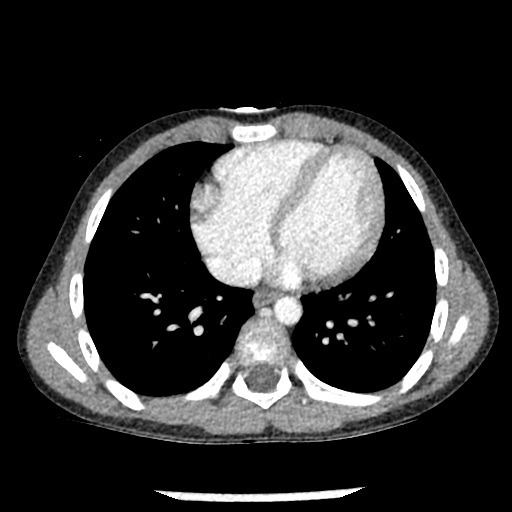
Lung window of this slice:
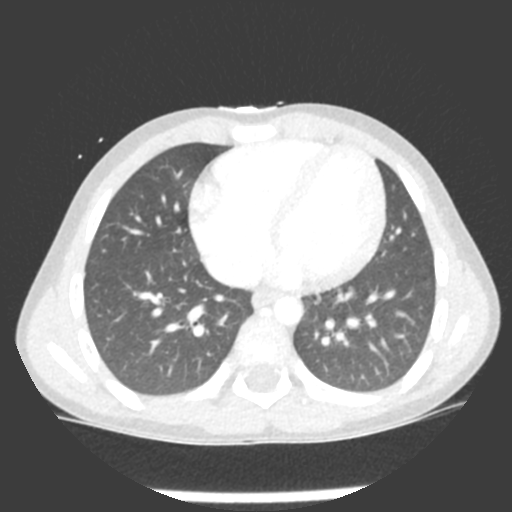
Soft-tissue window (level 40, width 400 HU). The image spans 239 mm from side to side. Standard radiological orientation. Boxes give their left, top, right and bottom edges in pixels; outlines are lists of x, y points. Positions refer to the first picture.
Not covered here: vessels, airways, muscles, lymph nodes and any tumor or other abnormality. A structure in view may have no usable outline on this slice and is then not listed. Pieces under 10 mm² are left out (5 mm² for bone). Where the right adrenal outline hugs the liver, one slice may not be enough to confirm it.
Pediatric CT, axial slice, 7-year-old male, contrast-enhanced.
Anatomy:
- Spinal canal: outline (259, 366) (271, 366) (279, 372) (279, 375) (275, 383) (268, 389) (254, 389) (250, 387) (245, 380) (245, 371) (250, 367)
- Right lung: outline (191, 142) (218, 144) (226, 146) (227, 150) (213, 158) (193, 182) (187, 204) (189, 233) (207, 273) (224, 286) (248, 290) (253, 310) (239, 326) (229, 352) (200, 385) (163, 395) (141, 393) (125, 385) (100, 356) (86, 318) (84, 268) (102, 217) (124, 183) (161, 152) with a hole (135, 291) (160, 291) (164, 296) (163, 303) (157, 306) (141, 300) (133, 294) with a hole (199, 303) (204, 304) (205, 313) (198, 322) (208, 333) (197, 337) (189, 327) (185, 327) (185, 316) with a hole (173, 321) (184, 327) (175, 332) (165, 332) (163, 329)
- Left lung: outline (378, 160) (397, 175) (421, 217) (433, 253) (435, 300) (423, 346) (411, 366) (390, 385) (370, 391) (353, 391) (317, 377) (297, 353) (292, 337) (306, 311) (303, 297) (315, 295) (316, 304) (322, 292) (337, 289) (335, 303) (345, 302) (354, 292) (351, 288) (344, 293) (339, 286) (351, 280) (378, 249) (386, 227) (386, 193) with a hole (373, 291) (379, 297) (367, 304) (365, 301) with a hole (369, 313) (376, 321) (374, 328) (365, 323) with a hole (329, 317) (336, 323) (334, 328) (346, 336) (350, 343) (348, 346) (332, 338) (328, 346) (321, 344) (321, 338) (329, 333) (323, 325) with a hole (348, 317) (359, 318) (360, 325) (348, 328) (345, 325)
- Heart: outline (276, 139) (354, 146) (368, 155) (379, 174) (384, 198) (384, 224) (379, 239) (362, 267) (335, 286) (314, 292) (266, 285) (237, 287) (216, 279) (202, 260) (190, 224) (191, 197) (196, 182) (212, 163) (228, 151)
- Esophagus: left=252, top=290, right=278, bottom=307
- Bones: outline (51, 343) (61, 348) (83, 372) (85, 376) (83, 380) (77, 379) (52, 356) (48, 348) (48, 346); outline (75, 275) (78, 275) (81, 278) (81, 287) (83, 295) (82, 307) (78, 315) (75, 315) (72, 312) (70, 306) (70, 283); outline (81, 331) (84, 331) (88, 334) (97, 352) (98, 364) (95, 369) (93, 369) (88, 364) (82, 353) (78, 340) (78, 335); outline (106, 193) (109, 194) (109, 197) (103, 213) (92, 236) (89, 239) (87, 239) (86, 228) (90, 214) (100, 198); outline (111, 380) (131, 391) (137, 397) (141, 404) (141, 407) (139, 409) (134, 409) (120, 401) (107, 386) (107, 383); outline (224, 364) (228, 367) (229, 371) (215, 394) (200, 399) (190, 399) (188, 397) (191, 393) (208, 382); outline (266, 125) (271, 126) (274, 129) (274, 132) (272, 135) (265, 139) (254, 141) (241, 141) (238, 140) (233, 134) (234, 129) (238, 126); outline (284, 371) (287, 374) (287, 377) (290, 382) (290, 387) (284, 395) (267, 407) (263, 407) (242, 397) (237, 394) (234, 390) (234, 382) (238, 377) (241, 377) (246, 387) (251, 392) (260, 394) (271, 393) (276, 389) (278, 382); left=247, top=342, right=273, bottom=359; outline (298, 363) (301, 363) (315, 378) (329, 386) (355, 394) (375, 396) (377, 399) (374, 402) (366, 405) (346, 405) (315, 399) (309, 395) (304, 383) (296, 372) (296, 366); left=399, top=168, right=424, bottom=208; outline (427, 352) (431, 354) (431, 360) (427, 368) (414, 384) (407, 389) (403, 389) (402, 385) (405, 376) (418, 359); outline (441, 301) (444, 301) (447, 304) (447, 319) (441, 336) (438, 339) (436, 339) (432, 334) (431, 327) (436, 307); left=435, top=250, right=447, bottom=284; left=451, top=317, right=467, bottom=342
- Skin surface: outline (304, 104) (342, 108) (380, 123) (407, 142) (434, 172) (473, 242) (496, 295) (498, 322) (495, 336) (476, 370) (448, 397) (409, 422) (364, 435) (325, 441) (235, 444) (167, 441) (90, 424) (49, 399) (32, 378) (22, 357) (18, 343) (20, 318) (64, 219) (97, 164) (131, 133) (170, 114) (205, 108)